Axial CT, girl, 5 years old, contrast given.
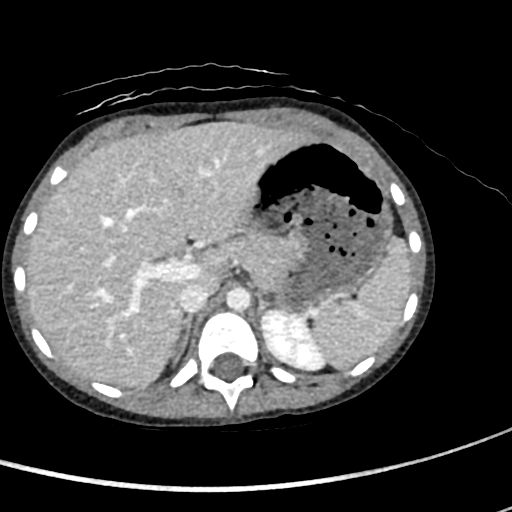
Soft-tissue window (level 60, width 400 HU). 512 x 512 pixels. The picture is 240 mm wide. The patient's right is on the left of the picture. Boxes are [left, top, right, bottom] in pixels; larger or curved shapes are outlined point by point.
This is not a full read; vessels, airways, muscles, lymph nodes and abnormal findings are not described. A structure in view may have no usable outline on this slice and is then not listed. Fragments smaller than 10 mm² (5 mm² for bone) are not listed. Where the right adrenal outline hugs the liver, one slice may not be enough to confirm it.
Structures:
- Liver: outline 211,123 264,126 312,134 318,138 274,157 259,172 247,193 241,221 220,245 227,264 220,287 210,292 192,284 179,292 180,331 156,379 144,387 132,388 81,375 50,346 30,306 28,255 46,206 80,162 99,148 132,136
- Right adrenal gland: outline 189,312 192,312 194,315 188,340 179,361 174,368 172,368 171,364 184,338 187,328 186,323 182,324
- Spinal canal: [215, 353, 242, 380]
- Pancreas: outline 235,237 285,238 291,244 296,257 295,267 285,283 276,290 259,289 254,282 252,268 230,257 223,249 224,244
- Stomach: outline 320,140 344,151 370,174 387,199 392,226 381,261 354,293 332,293 308,310 295,311 279,307 276,296 307,255 310,240 296,228 278,234 250,235 242,224 250,191 264,169 283,154
- Left adrenal gland: [258, 301, 266, 316]
- Left kidney: outline 270,308 297,313 303,317 325,358 326,365 324,367 315,371 298,369 280,361 269,351 264,340 261,319
- Spleen: outline 394,236 405,241 410,262 409,291 399,325 392,337 371,355 348,369 337,369 328,361 318,343 313,329 315,320 323,310 352,302 357,297 382,264
- Skeleton: [14, 267, 25, 290]; [24, 212, 37, 234]; [32, 329, 52, 357]; [50, 167, 66, 184]; [92, 382, 121, 397]; [171, 359, 197, 386]; outline 227,312 239,316 247,323 257,345 257,354 252,362 232,351 225,351 218,354 207,368 210,375 230,384 239,377 248,375 251,377 251,386 245,387 239,392 231,409 221,392 207,388 201,380 201,360 198,353 198,345 206,323 213,316; [272, 368, 294, 382]; [350, 357, 374, 375]; [390, 183, 404, 204]; [404, 294, 417, 320]; [409, 231, 420, 252]
- Outer skin contour: outline 265,94 316,100 343,110 366,129 412,184 427,217 435,261 429,310 415,339 391,370 368,389 339,404 302,415 238,425 146,429 97,415 74,404 31,363 1,308 1,242 31,183 70,132 114,108 147,101